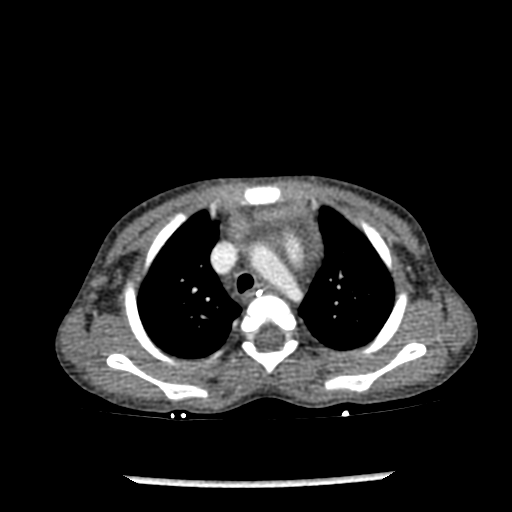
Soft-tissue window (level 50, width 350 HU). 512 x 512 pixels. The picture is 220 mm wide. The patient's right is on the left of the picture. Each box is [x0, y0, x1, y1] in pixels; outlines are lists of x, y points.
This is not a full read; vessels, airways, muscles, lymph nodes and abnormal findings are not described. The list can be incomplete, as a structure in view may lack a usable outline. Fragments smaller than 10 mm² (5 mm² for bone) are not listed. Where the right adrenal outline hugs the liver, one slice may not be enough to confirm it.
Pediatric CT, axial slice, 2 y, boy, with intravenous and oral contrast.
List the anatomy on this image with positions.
Right lung: outline 202,210 218,223 219,230 209,253 209,263 227,294 241,310 231,322 224,342 216,350 203,357 178,357 163,350 149,336 138,311 138,293 168,239 192,215. Esophagus: [252, 282, 273, 296]. Thymus: outline 290,202 306,206 315,219 321,242 322,257 319,265 311,274 307,271 310,252 310,237 305,226 298,219 292,218 267,225 260,225 254,220 253,217 254,211 257,208. Spinal canal: [254, 324, 281, 350]. Left lung: outline 324,206 340,214 367,239 393,283 393,304 380,329 366,343 350,349 335,349 322,343 298,312 325,254 318,222. The bones are at outline 112,354 121,354 125,356 140,371 156,380 168,384 194,386 205,391 207,394 204,397 200,395 189,395 176,399 170,398 155,383 130,371 114,368 108,365 107,359; outline 129,288 133,291 137,314 145,335 151,344 170,361 160,359 149,352 141,344 132,330 128,319 125,303 126,292; outline 180,214 184,217 184,219 166,238 147,264 148,252 154,240 158,234; outline 260,293 262,296 274,296 281,300 287,306 295,321 291,337 297,343 294,349 270,371 250,355 242,346 248,340 246,333 242,329 242,322 248,315 247,310 250,304 with a hole 267,318 270,318 284,330 286,343 281,351 258,353 253,346 253,332; [245, 187, 279, 203]; outline 410,343 422,344 425,347 425,352 422,355 398,364 379,375 372,381 366,389 358,391 347,387 326,387 326,383 328,381 339,376 365,375 373,373 383,368 389,364 405,346; outline 363,224 373,229 383,241 389,252 389,265 384,260 368,237 363,227; outline 402,295 405,297 406,301 397,328 391,337 382,346 373,351 366,352 365,351 376,340 392,313 397,301. Skin surface: outline 284,174 325,176 357,184 396,202 415,219 437,264 475,320 477,335 473,349 448,379 414,397 377,405 344,402 323,409 310,409 275,397 260,397 223,413 201,415 180,408 144,412 119,407 93,395 66,372 56,351 58,330 106,235 127,212 165,190 198,180.